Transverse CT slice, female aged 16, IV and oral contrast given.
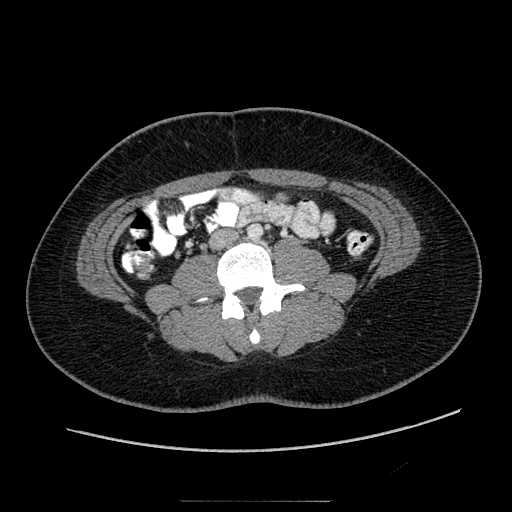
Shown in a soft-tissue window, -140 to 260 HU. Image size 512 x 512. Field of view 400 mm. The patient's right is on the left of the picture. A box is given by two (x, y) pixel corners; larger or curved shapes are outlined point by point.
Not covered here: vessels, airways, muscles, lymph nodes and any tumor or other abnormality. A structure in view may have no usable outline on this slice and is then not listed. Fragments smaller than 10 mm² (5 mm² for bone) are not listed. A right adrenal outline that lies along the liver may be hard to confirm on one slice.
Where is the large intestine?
At (121, 214)-(155, 277); (346, 228)-(372, 258).
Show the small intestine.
Outline (222, 186) (248, 188) (270, 195) (282, 193) (292, 204) (304, 198) (310, 199) (322, 211) (330, 210) (333, 213) (334, 230) (327, 236) (307, 239) (287, 226) (256, 221) (240, 228) (218, 227) (208, 232) (203, 218) (218, 205) (212, 200) (195, 205) (184, 214) (185, 232) (170, 255) (160, 255) (153, 243) (152, 219) (141, 209) (152, 201) (158, 202) (156, 216) (166, 229) (167, 218) (182, 209) (181, 197) (184, 194).
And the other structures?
Skeleton: (198, 298)-(206, 301); outline (241, 243) (254, 244) (268, 250) (272, 276) (277, 284) (298, 283) (304, 289) (285, 293) (280, 301) (281, 308) (264, 315) (259, 308) (261, 303) (259, 298) (263, 288) (244, 286) (232, 292) (239, 299) (244, 313) (243, 317) (224, 319) (222, 304) (226, 293) (218, 279) (218, 262) (229, 249); (249, 330)-(260, 343)
Outer skin contour: outline (262, 107) (308, 110) (358, 126) (401, 153) (446, 195) (468, 225) (481, 264) (479, 300) (462, 340) (440, 364) (399, 389) (336, 409) (247, 403) (198, 413) (163, 413) (118, 403) (75, 382) (43, 353) (34, 338) (26, 311) (30, 264) (62, 202) (103, 154) (145, 126) (183, 114)